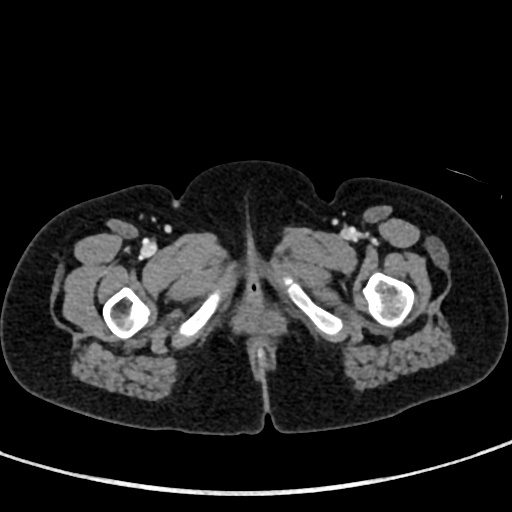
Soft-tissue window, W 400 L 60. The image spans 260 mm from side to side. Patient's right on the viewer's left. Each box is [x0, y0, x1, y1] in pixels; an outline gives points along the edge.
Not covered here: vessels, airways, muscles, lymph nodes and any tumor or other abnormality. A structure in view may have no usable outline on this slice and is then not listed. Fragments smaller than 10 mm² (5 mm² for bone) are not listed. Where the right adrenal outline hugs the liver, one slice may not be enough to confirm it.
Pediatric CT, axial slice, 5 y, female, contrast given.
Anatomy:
[{"structure": "right proximal femur", "location": ["[103, 288, 149, 338]"], "area": "4.1 cm²"},
{"structure": "left proximal femur", "location": ["[364, 274, 413, 327]"], "area": "4.9 cm²"},
{"structure": "other bones", "location": ["outline 213,294 217,294 218,299 215,308 204,324 191,335 181,333 180,329 182,325", "outline 289,277 293,279 301,290 316,306 340,320 341,327 338,331 334,334 330,334 320,329 294,301 284,283 285,279"]},
{"structure": "skin surface", "location": ["outline 241,160 285,164 303,173 324,192 354,178 390,180 423,190 455,209 487,247 510,298 510,339 489,374 463,391 393,417 314,433 285,433 271,429 243,435 132,431 64,412 25,390 1,361 1,294 37,232 60,212 86,200 143,184 178,189 213,166"]}]